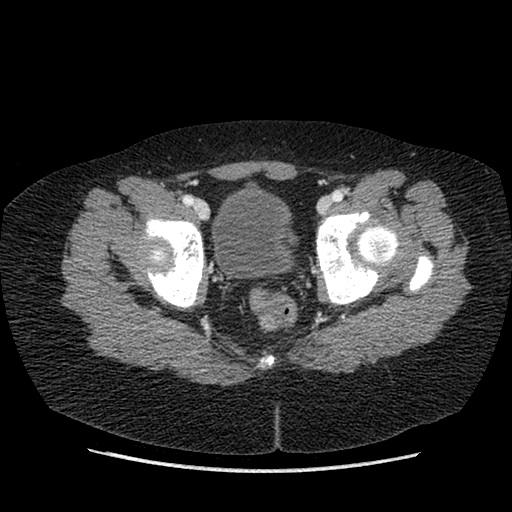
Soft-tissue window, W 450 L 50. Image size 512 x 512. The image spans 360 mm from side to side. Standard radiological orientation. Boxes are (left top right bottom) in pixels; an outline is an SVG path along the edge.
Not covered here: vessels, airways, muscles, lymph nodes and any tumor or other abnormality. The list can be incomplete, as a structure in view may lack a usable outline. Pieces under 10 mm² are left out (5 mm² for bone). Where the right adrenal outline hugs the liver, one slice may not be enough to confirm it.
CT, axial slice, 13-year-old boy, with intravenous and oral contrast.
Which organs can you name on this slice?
Large intestine, urinary bladder, rectum, right femoral head and left femoral head.
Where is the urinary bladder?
Outline M244 188L265 190L287 205L291 220L286 235L294 260L287 270L237 277L224 272L218 265L213 246L214 220L223 202Z.
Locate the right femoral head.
At (150 247 166 263).
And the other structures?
- Large intestine: (288 230 298 247)
- Rectum: (248 287 297 332)
- Left femoral head: (358 226 397 263); outline M421 256L427 257L431 261L432 267L428 279L420 287L413 291L410 289V282L416 271L418 259Z
- Other bones: outline M152 219L186 221L199 232L203 253L202 276L198 283L196 298L190 305L183 307L169 302L158 294L148 277V272L153 275L162 273L165 276L175 266L174 249L170 243L162 237L149 236L146 231L147 223Z; (262 356 273 364); outline M362 212H367L369 216L364 222L356 223L346 238L345 248L355 267L360 264L365 269L373 270L378 277L367 294L347 303H337L329 298L324 273L320 268L316 241L318 231L330 216Z
- Skin surface: outline M236 120H317L365 128L411 144L463 154L485 164L496 174L510 217V294L487 363L470 394L455 412L392 439L345 451L317 455L269 453L255 457H226L130 441L70 419L49 405L20 354L1 294L0 240L4 210L27 187L61 168L112 154L177 128Z